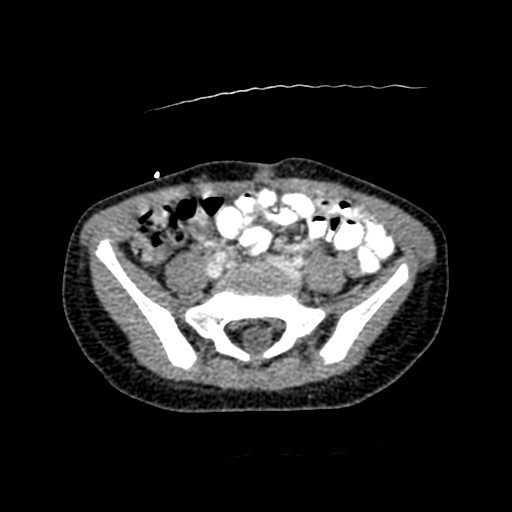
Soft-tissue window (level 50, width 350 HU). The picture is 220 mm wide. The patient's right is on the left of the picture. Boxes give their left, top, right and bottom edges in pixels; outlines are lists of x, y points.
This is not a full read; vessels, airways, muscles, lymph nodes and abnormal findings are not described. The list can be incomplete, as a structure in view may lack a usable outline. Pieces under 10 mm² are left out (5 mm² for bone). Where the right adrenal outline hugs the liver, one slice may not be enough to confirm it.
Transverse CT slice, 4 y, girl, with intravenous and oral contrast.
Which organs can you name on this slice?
Small intestine and large intestine.
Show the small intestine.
Outline (260, 186) (358, 202) (390, 233) (395, 242) (395, 252) (379, 267) (366, 272) (354, 251) (337, 248) (324, 239) (309, 237) (307, 227) (296, 222) (278, 233) (265, 252) (251, 255) (226, 239) (217, 228) (216, 221) (225, 207).
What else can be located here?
Large intestine: outline (202, 193) (229, 196) (215, 218) (214, 232) (203, 241) (187, 237) (163, 262) (151, 268) (143, 267) (129, 247) (131, 227) (137, 216) (159, 204); left=337, top=251, right=361, bottom=277
Skeleton: outline (106, 239) (116, 260) (130, 281) (147, 298) (167, 310) (173, 318) (179, 332) (189, 344) (196, 357) (188, 368) (176, 366) (171, 362) (160, 338) (137, 303) (97, 256) (98, 246) (101, 241); outline (221, 292) (243, 298) (278, 297) (289, 294) (300, 305) (321, 310) (324, 316) (308, 333) (297, 337) (286, 350) (269, 357) (265, 357) (264, 353) (281, 339) (286, 330) (286, 322) (283, 319) (263, 316) (228, 321) (222, 330) (235, 347) (249, 356) (247, 360) (243, 360) (218, 351) (215, 342) (200, 334) (185, 317) (188, 310) (204, 304); outline (402, 264) (405, 264) (407, 268) (407, 279) (393, 291) (372, 314) (351, 343) (343, 358) (338, 361) (326, 363) (320, 351) (334, 334) (340, 318) (347, 311) (375, 294)
Outer skin contour: outline (289, 158) (318, 161) (381, 186) (421, 208) (438, 224) (447, 246) (448, 294) (441, 324) (427, 349) (389, 386) (359, 403) (340, 408) (179, 412) (143, 403) (113, 387) (80, 349) (63, 307) (64, 260) (71, 234) (82, 215) (110, 195) (197, 164)